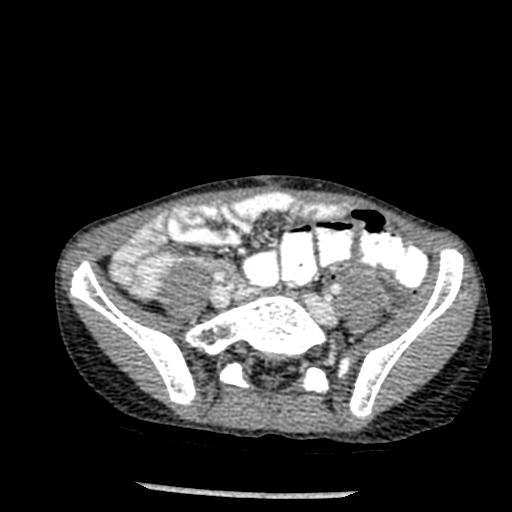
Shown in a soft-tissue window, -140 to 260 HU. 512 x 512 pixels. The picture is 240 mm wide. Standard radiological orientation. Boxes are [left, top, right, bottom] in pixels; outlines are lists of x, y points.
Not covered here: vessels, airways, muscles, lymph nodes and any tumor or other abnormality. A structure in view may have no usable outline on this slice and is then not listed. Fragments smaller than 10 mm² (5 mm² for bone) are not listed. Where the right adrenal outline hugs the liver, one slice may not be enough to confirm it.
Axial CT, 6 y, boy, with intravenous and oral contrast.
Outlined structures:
- Small intestine: outline 274,190 286,191 310,202 344,202 346,215 297,217 283,212 267,212 255,220 249,233 240,235 242,243 238,246 176,242 165,245 181,255 230,261 244,282 260,290 261,295 234,302 234,287 226,271 192,260 182,260 174,265 153,298 147,301 137,299 111,278 108,263 115,250 167,206 214,199 230,201
- Large intestine: outline 351,207 381,211 429,259 419,294 410,291 408,303 399,312 386,315 380,286 369,276 326,279 327,271 337,265 378,266 407,287 380,263 350,259 336,261 321,268 302,286 285,283 258,287 246,278 244,260 254,252 277,249 286,229 313,220 344,220
- Bones: outline 84,261 89,264 102,291 118,310 136,323 165,334 177,346 195,391 189,403 172,401 161,374 145,350 103,314 72,295 70,289 74,271; outline 273,296 291,298 302,307 322,331 324,340 299,354 291,355 262,351 245,339 233,341 212,354 186,340 186,334 197,325 262,297; [220, 363, 248, 387]; [303, 367, 327, 391]; [339, 359, 348, 375]; outline 445,249 454,249 463,259 462,277 453,301 400,354 380,384 371,411 363,417 355,415 350,408 350,402 366,356 370,351 397,339 420,316 434,291 440,270 440,253
- Skin surface: outline 258,174 299,175 337,182 444,226 467,243 485,283 492,340 482,373 461,407 448,421 402,440 374,445 274,436 235,437 132,418 109,405 82,379 62,342 54,300 56,264 67,241 91,222 172,192 206,182